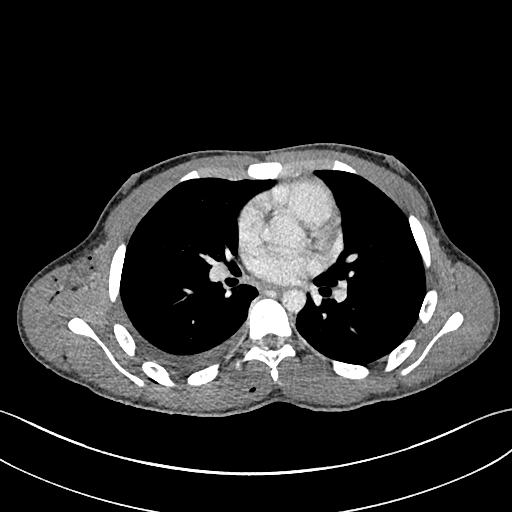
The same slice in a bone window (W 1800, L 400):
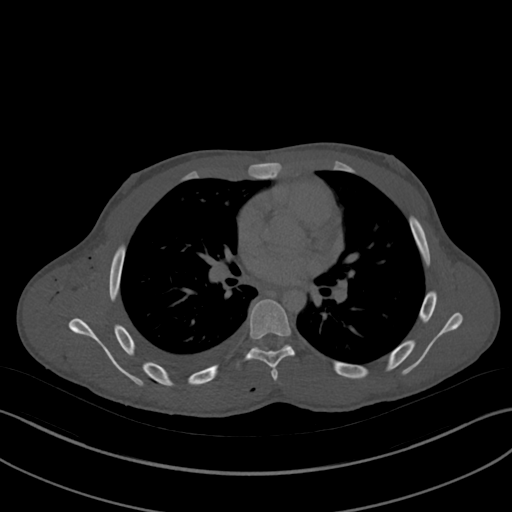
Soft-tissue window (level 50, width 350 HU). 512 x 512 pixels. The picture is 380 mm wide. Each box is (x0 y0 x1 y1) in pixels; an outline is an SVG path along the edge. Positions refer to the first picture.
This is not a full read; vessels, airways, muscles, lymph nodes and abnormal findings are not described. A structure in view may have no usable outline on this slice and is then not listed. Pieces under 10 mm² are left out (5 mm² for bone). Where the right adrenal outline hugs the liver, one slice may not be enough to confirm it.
Axial CT, male aged 15, with contrast.
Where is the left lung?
Outline M319 170H338L360 176L381 191L406 218L423 267L425 293L415 322L389 352L367 363H349L325 355L311 345L296 326V318L309 299L317 307L327 298L339 304L348 296L345 277L329 287L331 292L328 295H323L320 292L323 286L315 283V278L333 266L344 250L342 210L330 187L317 175Z with a hole M355 251L358 258L346 264L343 261L345 257Z with a hole M351 269L355 273L348 278L347 273Z.
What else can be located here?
- Spinal canal: (263 333 278 347)
- Right lung: outline M200 178L270 182L237 212L236 251L232 252L224 244L222 259H215L207 252L197 253L210 266L207 278L221 285L225 298L241 284L252 286L257 294L249 302L243 322L220 343L196 353H171L151 343L134 326L122 302L120 281L126 249L141 220L175 186Z with a hole M183 287L195 292L175 304L185 295L181 290Z; (227 278 237 285); (229 263 237 273)
- Heart: outline M297 178H314L328 190L341 225V251L327 268L302 281L281 282L261 277L248 270L241 261L238 245L240 214L258 194Z
- Esophagus: (260 282 284 293)
- Bones: outline M75 317L83 320L108 349L116 362L128 373L139 378L143 382V384L138 385L125 374L122 373L112 363L103 348L93 338L73 332L68 327V323Z; outline M121 245H123L125 249L124 256L121 266L118 291L115 299L112 301L109 296V270L114 254Z; outline M116 324L123 326L134 341L135 347L132 355H129L122 348L116 339L114 333V326Z; outline M146 362H153L161 366L166 371L173 385L166 386L150 377L142 369L143 364Z; (182 171 198 179); (188 364 217 385); outline M286 344L291 346L295 353L292 356H286L282 358L278 362L275 367L277 370V378L275 380L270 373L272 368L265 362L259 359H244L245 355L254 346L266 351H275L279 350Z; (248 162 281 178); (249 299 290 339); (333 161 354 171); (333 361 368 378); outline M407 340H413L415 342L413 349L401 363L394 368L387 370L386 368L388 365L389 355L398 346Z; outline M456 312H459L463 318L457 328L443 333L439 336L431 345L422 360L406 374H403L402 370L410 366L420 357L428 344L444 326L448 319Z; outline M411 216H413L420 223L425 233L430 254L429 265L426 264L414 238L409 220Z; (419 291 437 322)
- Skin surface: outline M317 143L365 148L401 162L427 192L447 236L485 273L497 297L499 320L489 345L467 366L412 395L354 409L318 411L276 401L241 413L204 417L153 411L109 399L52 371L27 349L17 322L18 305L26 286L44 267L87 236L108 202L131 176L159 162L191 152H252Z